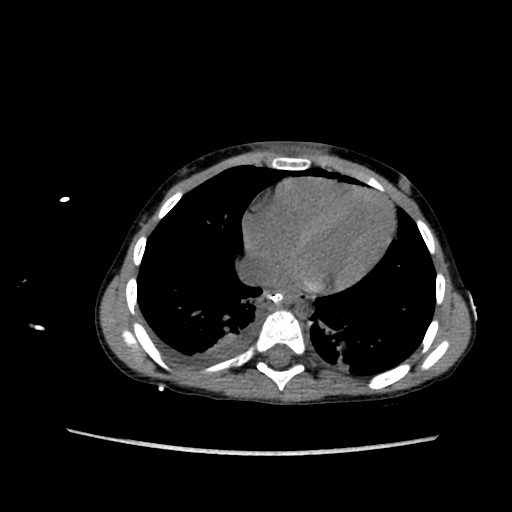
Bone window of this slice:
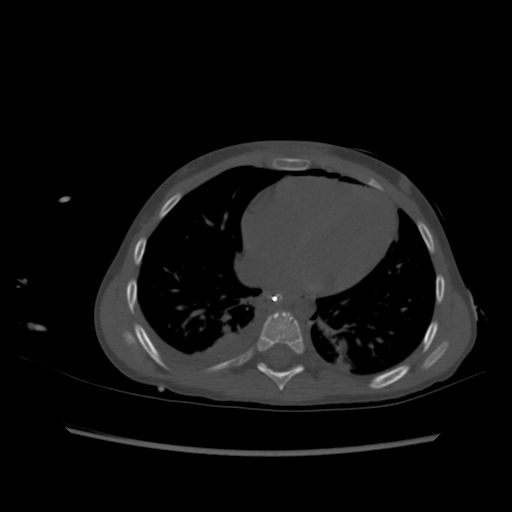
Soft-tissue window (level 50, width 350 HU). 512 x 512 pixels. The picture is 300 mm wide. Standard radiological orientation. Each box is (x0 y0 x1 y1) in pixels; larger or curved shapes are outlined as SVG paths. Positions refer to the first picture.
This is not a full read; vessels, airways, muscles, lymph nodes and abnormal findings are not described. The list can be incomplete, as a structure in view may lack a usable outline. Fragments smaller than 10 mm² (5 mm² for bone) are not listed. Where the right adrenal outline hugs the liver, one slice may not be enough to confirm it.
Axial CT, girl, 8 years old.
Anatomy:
Spinal canal at outline M277 344H284L291 353V358L288 364L282 367L272 365L268 359V352L272 347Z. The right lung is at outline M236 166L292 173L261 190L241 216L242 247L235 256L233 268L244 285L259 291L254 296L241 299L243 304L253 307V318L234 331L225 325L222 335L212 345L202 351L184 353L166 343L140 309L137 281L146 242L185 194Z; 54.6 cm². The left lung is at (306 168 333 175); outline M313 326H316L317 329L321 331L322 334L332 344L335 349L337 355L333 361H327L316 350L310 334V331Z; outline M400 210L417 227L433 265V312L419 344L404 359L382 371L361 375L352 372L346 354L348 345L343 338L337 337L350 326L345 323L335 329L319 315L314 317L316 300L351 288L375 268L390 245L398 240Z; 37.8 cm². The heart is at outline M294 177L327 178L370 188L386 195L394 207L395 228L386 249L362 277L339 291L325 294L291 292L279 287L252 285L240 276L239 265L246 252L244 214L280 181Z; 50.1 cm². Esophagus at (267 289 285 304). The right nipple region is at (182 167 189 175). The left nipple region is at (398 176 412 195). The bones are at (124 332 135 343); (126 279 136 312); (133 238 145 264); outline M136 324H138L144 329L157 350L159 358L165 367L158 363L139 342L134 329V326Z; (159 193 180 217); outline M249 351H251L249 358L240 365L226 366L216 370L209 369L222 362L232 360L235 357Z; outline M283 311L288 312L297 321L303 344L302 351L296 352L282 341H278L266 349H258L257 345L264 323L269 316L276 312Z; outline M260 363L264 364L269 369L275 372L287 371L299 365L302 366L303 369L300 372L294 374L280 389L278 384L271 377L258 369L257 366Z; outline M277 157L309 160L310 163L309 167L302 169L277 168L273 166L274 160Z; (368 178 382 189); outline M403 365L408 366V369L406 373L396 381L380 388H373L370 386L375 377Z; (418 222 434 252); (423 322 437 351); (423 342 447 368); (436 275 445 302). The skin surface is at outline M264 140H301L356 150L394 168L421 193L439 221L477 318L473 342L448 377L414 393L384 401L287 407L181 395L165 383L148 385L137 381L112 362L96 331V299L112 261L144 205L175 172L193 160L223 148Z.